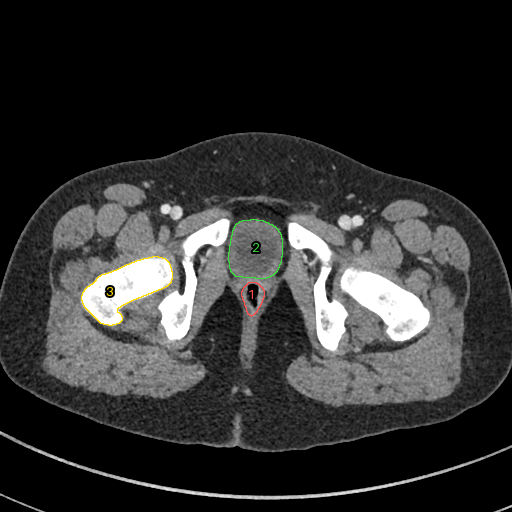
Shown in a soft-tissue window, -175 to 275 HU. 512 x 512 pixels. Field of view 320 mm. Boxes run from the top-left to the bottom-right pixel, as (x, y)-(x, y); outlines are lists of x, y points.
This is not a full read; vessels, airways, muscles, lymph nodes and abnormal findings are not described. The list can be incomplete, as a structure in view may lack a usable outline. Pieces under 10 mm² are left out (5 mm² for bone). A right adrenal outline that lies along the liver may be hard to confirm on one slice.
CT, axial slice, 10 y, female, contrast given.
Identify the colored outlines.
1: rectum
2: bladder
3: upper right femur
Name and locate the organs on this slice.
[{"structure": "upper right femur", "location": ["outline (152, 256) (165, 258) (169, 262) (172, 271) (171, 282) (161, 289) (119, 307) (117, 311) (122, 316) (119, 323) (112, 325) (100, 323) (84, 307) (81, 300) (82, 292) (98, 276) (136, 260)"]},
{"structure": "bladder", "location": ["outline (250, 219) (268, 222) (275, 226) (281, 234) (281, 262) (277, 271) (266, 278) (235, 276) (229, 268) (228, 252) (232, 230) (239, 221)"]},
{"structure": "rectum", "location": ["(241, 282)-(264, 316)"]},
{"structure": "upper left femur", "location": ["outline (349, 266) (377, 274) (415, 295) (429, 313) (427, 324) (407, 339) (392, 340) (386, 331) (385, 322) (378, 314) (349, 293) (341, 290) (340, 281)"]},
{"structure": "remaining bones", "location": ["outline (221, 219) (226, 219) (229, 222) (224, 241) (218, 246) (210, 243) (202, 244) (189, 259) (196, 278) (190, 324) (187, 332) (181, 338) (171, 340) (166, 335) (161, 323) (162, 313) (158, 307) (172, 292) (177, 291) (180, 295) (184, 293) (186, 272) (182, 263) (185, 258) (183, 244) (193, 233)", "outline (292, 222) (314, 233) (326, 244) (331, 253) (326, 266) (330, 269) (324, 282) (325, 296) (330, 303) (334, 300) (338, 301) (347, 313) (344, 320) (345, 330) (334, 350) (330, 350) (321, 344) (317, 336) (315, 323) (313, 287) (325, 264) (312, 249) (308, 247) (296, 249) (290, 243) (288, 226)"]},
{"structure": "body surface (skin)", "location": ["outline (240, 132) (270, 132) (311, 140) (377, 170) (433, 186) (459, 200) (475, 214) (493, 239) (510, 273) (511, 283) (510, 375) (486, 400) (447, 421) (425, 427) (337, 445) (261, 454) (239, 447) (170, 443) (114, 429) (40, 399) (1, 370) (1, 275) (24, 227) (54, 191) (76, 176) (96, 168) (156, 158) (210, 138)"]}]